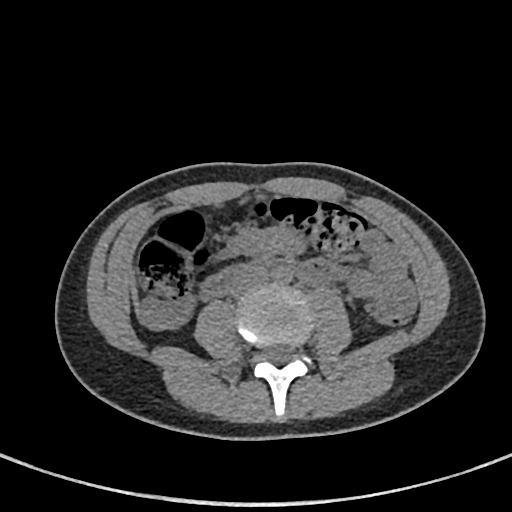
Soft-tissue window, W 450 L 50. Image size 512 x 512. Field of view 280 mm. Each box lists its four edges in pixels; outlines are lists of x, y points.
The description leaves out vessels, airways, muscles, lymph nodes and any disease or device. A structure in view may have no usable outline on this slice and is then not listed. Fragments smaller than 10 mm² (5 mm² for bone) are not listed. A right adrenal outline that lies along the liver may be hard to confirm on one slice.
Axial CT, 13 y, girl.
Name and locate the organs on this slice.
[{"structure": "liver", "location": ["left=130, top=266, right=138, bottom=314"]},
{"structure": "large bowel", "location": ["outline (188, 208) (206, 215) (209, 222) (206, 239) (213, 250) (213, 257) (195, 276) (196, 310) (189, 323) (176, 330) (150, 331) (139, 319) (144, 292) (138, 278) (138, 250) (162, 219)", "outline (284, 196) (329, 200) (364, 216) (370, 224) (360, 244) (360, 258) (346, 263) (324, 257) (308, 248) (306, 240) (297, 229) (276, 221) (261, 219) (250, 209) (257, 200)", "left=379, top=311, right=415, bottom=326"]},
{"structure": "duodenum", "location": ["outline (263, 257) (268, 257) (269, 261) (250, 283) (240, 289) (214, 298) (202, 298) (202, 285) (206, 279) (230, 266) (250, 263)"]},
{"structure": "small bowel", "location": ["left=215, top=226, right=305, bottom=261", "outline (371, 228) (376, 228) (391, 239) (406, 258) (407, 276) (415, 284) (418, 302) (405, 313) (377, 318) (370, 308) (371, 301) (368, 297) (353, 295) (339, 283) (307, 284) (298, 280) (294, 274) (299, 262) (313, 257) (348, 267) (367, 265) (368, 257) (363, 244)"]},
{"structure": "bone", "location": ["left=239, top=327, right=258, bottom=341", "outline (296, 360) (302, 362) (307, 370) (303, 375) (297, 375) (289, 382) (285, 392) (285, 403) (283, 409) (284, 411) (282, 414) (277, 415) (275, 412) (274, 399) (270, 384) (264, 377) (258, 377) (255, 375) (255, 367) (259, 363) (267, 362) (278, 370) (281, 370) (288, 364)"]},
{"structure": "body surface (skin)", "location": ["outline (208, 162) (318, 162) (339, 166) (379, 182) (425, 212) (460, 248) (481, 289) (485, 327) (480, 348) (467, 370) (431, 400) (383, 423) (332, 435) (259, 441) (216, 439) (173, 431) (127, 415) (92, 394) (68, 367) (56, 335) (56, 293) (66, 260) (85, 228) (122, 193) (158, 174)"]}]